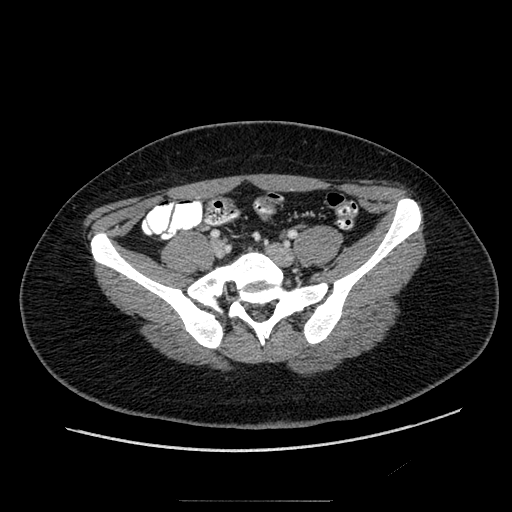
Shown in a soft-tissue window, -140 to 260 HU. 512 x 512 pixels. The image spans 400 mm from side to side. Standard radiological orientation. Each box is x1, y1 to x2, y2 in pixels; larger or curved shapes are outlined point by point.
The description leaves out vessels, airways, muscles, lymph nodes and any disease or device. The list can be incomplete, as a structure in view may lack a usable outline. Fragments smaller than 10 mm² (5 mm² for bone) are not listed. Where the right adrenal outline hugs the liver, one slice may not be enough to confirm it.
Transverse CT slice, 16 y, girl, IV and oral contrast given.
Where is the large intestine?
At x1=204 y1=197 x2=240 y2=226; x1=253 y1=193 x2=282 y2=221; x1=325 y1=191 x2=358 y2=229.
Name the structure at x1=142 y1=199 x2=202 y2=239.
Small intestine.
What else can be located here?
- Bones: outline [99, 233, 105, 234, 118, 254, 135, 270, 155, 282, 181, 290, 196, 307, 211, 314, 222, 329, 219, 344, 210, 348, 199, 343, 186, 330, 179, 314, 163, 298, 112, 267, 98, 262, 92, 253, 91, 242]; outline [249, 253, 264, 255, 281, 270, 283, 277, 279, 287, 284, 292, 322, 283, 327, 285, 326, 292, 319, 300, 280, 318, 264, 338, 263, 344, 254, 328, 245, 320, 236, 315, 230, 316, 230, 306, 236, 301, 251, 319, 261, 323, 273, 315, 280, 300, 278, 297, 263, 303, 246, 301, 241, 298, 236, 283, 230, 279, 223, 283, 219, 295, 212, 296, 218, 311, 191, 297, 187, 291, 192, 284, 211, 271, 231, 265] with a hole [257, 279, 265, 281, 261, 287, 250, 286, 241, 289, 246, 282]; outline [402, 199, 410, 199, 416, 203, 420, 213, 418, 228, 395, 245, 357, 280, 349, 290, 342, 306, 342, 313, 331, 331, 321, 341, 310, 343, 304, 333, 305, 325, 317, 307, 323, 304, 333, 293, 334, 282, 361, 267, 374, 254, 388, 232, 398, 202]
- Skin surface: outline [245, 120, 299, 122, 364, 138, 409, 160, 441, 186, 485, 247, 495, 270, 499, 292, 497, 318, 491, 336, 465, 370, 432, 391, 394, 409, 351, 421, 335, 421, 302, 429, 195, 427, 133, 417, 80, 397, 48, 372, 26, 337, 20, 313, 20, 288, 30, 256, 59, 210, 98, 174, 159, 138, 196, 126]